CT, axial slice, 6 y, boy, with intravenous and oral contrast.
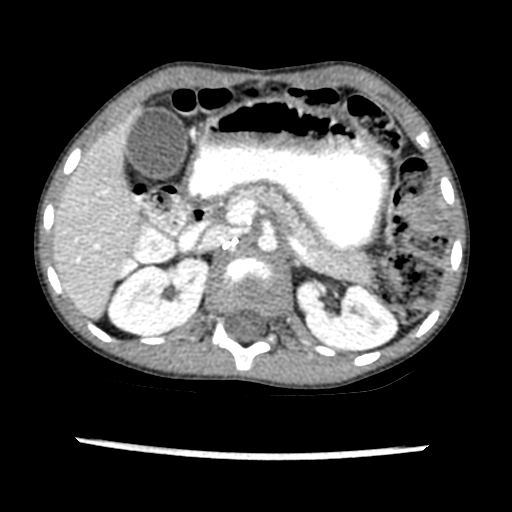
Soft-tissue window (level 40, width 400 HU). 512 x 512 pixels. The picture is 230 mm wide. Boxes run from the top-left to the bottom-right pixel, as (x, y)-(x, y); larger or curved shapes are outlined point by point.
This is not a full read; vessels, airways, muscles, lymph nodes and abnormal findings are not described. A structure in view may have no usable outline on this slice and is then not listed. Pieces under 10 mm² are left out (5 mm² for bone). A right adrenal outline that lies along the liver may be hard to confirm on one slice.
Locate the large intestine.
Outline (130, 178) (147, 182) (176, 183) (185, 201) (185, 216) (174, 238) (176, 253) (171, 259) (141, 263) (118, 279) (119, 273) (132, 259) (146, 228) (146, 220) (138, 198) (130, 186); outline (247, 83) (259, 87) (279, 84) (299, 87) (332, 86) (364, 94) (391, 116) (402, 136) (402, 147) (398, 153) (389, 154) (348, 117) (287, 96) (254, 96) (214, 112) (199, 112) (190, 116) (177, 111) (169, 99) (170, 91) (177, 87) (218, 86) (236, 89); outline (411, 153) (422, 155) (432, 172) (434, 188) (449, 226) (450, 249) (437, 299) (421, 316) (403, 324) (378, 295) (375, 280) (396, 166) (402, 157).
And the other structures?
Spinal canal: (224, 311)-(264, 341)
Liver: outline (126, 117) (129, 119) (123, 133) (122, 164) (127, 185) (141, 212) (143, 229) (113, 280) (103, 313) (94, 318) (71, 300) (60, 280) (54, 255) (55, 221) (63, 193) (79, 164)
Gallbladder: outline (151, 108) (172, 113) (181, 122) (186, 134) (186, 152) (183, 160) (180, 166) (167, 177) (149, 177) (139, 173) (130, 163) (126, 153) (125, 138) (128, 127) (137, 115)
Stomach: outline (266, 97) (289, 100) (340, 116) (383, 154) (389, 168) (389, 184) (379, 229) (370, 245) (355, 251) (331, 249) (318, 238) (288, 196) (264, 181) (247, 183) (208, 202) (195, 201) (188, 195) (186, 171) (204, 125) (231, 106)
Pancreas: outline (249, 186) (265, 186) (278, 192) (328, 251) (335, 254) (363, 252) (373, 267) (372, 283) (363, 285) (346, 281) (318, 272) (307, 265) (303, 260) (306, 253) (299, 241) (263, 201) (249, 196) (229, 208) (225, 206) (234, 192)
Duodenum: (176, 205)-(215, 252)
Right kidney: outline (186, 258) (203, 260) (208, 266) (200, 302) (188, 319) (165, 333) (153, 336) (124, 331) (112, 322) (108, 315) (111, 297) (129, 275) (146, 266) (167, 270)
Left kidney: outline (307, 280) (317, 280) (325, 286) (322, 301) (331, 313) (340, 310) (345, 291) (350, 286) (365, 289) (395, 318) (395, 334) (381, 345) (359, 351) (337, 349) (322, 343) (309, 330) (297, 298) (298, 287)
Skeleton: (43, 205)-(54, 229); (47, 267)-(61, 293); (64, 149)-(80, 174); (88, 324)-(111, 341); (142, 337)-(163, 344); outline (219, 323) (222, 325) (227, 336) (241, 347) (245, 349) (257, 342) (262, 341) (268, 344) (269, 349) (255, 355) (252, 358) (251, 364) (248, 369) (238, 369) (236, 367) (235, 359) (232, 353) (228, 349) (221, 347) (218, 344) (215, 344) (212, 340); (225, 258)-(269, 281); (316, 346)-(334, 355); (354, 352)-(379, 365); (416, 132)-(428, 147); (416, 310)-(439, 336); (440, 177)-(454, 203); (450, 241)-(461, 269)
Outer skin contour: outline (176, 61) (260, 69) (324, 61) (352, 62) (377, 72) (413, 102) (432, 126) (453, 165) (469, 224) (469, 260) (463, 289) (449, 319) (430, 342) (402, 363) (355, 383) (329, 389) (283, 389) (236, 381) (177, 380) (149, 375) (103, 357) (66, 329) (43, 293) (34, 261) (36, 211) (46, 180) (68, 142) (103, 104) (145, 72)